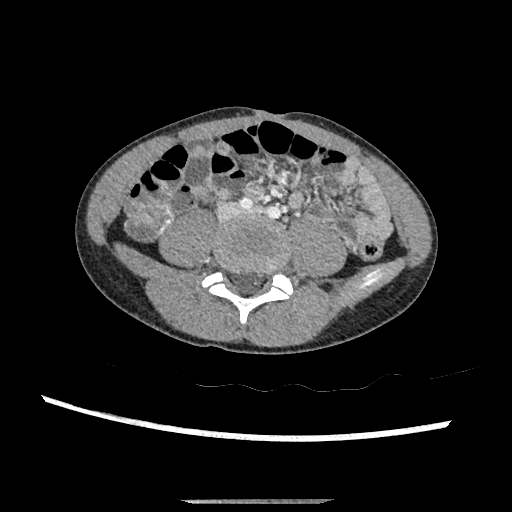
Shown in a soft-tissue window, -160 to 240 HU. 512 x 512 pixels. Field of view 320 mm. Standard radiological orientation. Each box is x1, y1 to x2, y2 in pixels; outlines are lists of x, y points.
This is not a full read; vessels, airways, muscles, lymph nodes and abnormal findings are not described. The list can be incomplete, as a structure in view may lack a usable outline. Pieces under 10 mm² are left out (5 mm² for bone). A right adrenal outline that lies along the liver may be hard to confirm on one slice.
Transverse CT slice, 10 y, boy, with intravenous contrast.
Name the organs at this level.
Small intestine and large intestine.
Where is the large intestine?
Outline [180, 143, 187, 147, 188, 158, 181, 182, 170, 201, 172, 220, 153, 241, 135, 241, 123, 229, 126, 221, 123, 212, 126, 196, 143, 171, 158, 156]; outline [366, 235, 371, 235, 379, 240, 382, 240, 385, 243, 381, 255, 373, 262, 364, 260, 358, 253, 358, 247]; 17.5 cm².
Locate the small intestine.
Outline [263, 120, 277, 121, 314, 142, 358, 160, 375, 177, 388, 202, 393, 228, 390, 235, 382, 239, 367, 232, 352, 252, 330, 224, 288, 206, 289, 194, 300, 190, 298, 175, 286, 169, 269, 169, 253, 180, 266, 189, 265, 195, 257, 201, 246, 196, 211, 201, 174, 218, 172, 199, 182, 184, 189, 160, 185, 142, 216, 136] with a hole [312, 190, 334, 194, 340, 211, 335, 212, 318, 200, 307, 203, 300, 192]; 54.8 cm².
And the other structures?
Bones: outline [218, 272, 222, 275, 222, 279, 221, 281, 217, 281, 212, 284, 215, 285, 222, 283, 229, 291, 241, 298, 254, 298, 267, 293, 273, 286, 273, 277, 277, 274, 281, 274, 289, 280, 292, 286, 292, 292, 286, 299, 265, 301, 258, 304, 248, 312, 245, 322, 242, 323, 239, 318, 239, 309, 231, 300, 210, 292, 209, 289, 211, 287, 209, 285, 206, 287, 202, 285, 203, 280, 207, 276]; x1=364 y1=272 x2=375 y2=285
Skin surface: outline [232, 106, 274, 115, 301, 112, 331, 120, 379, 150, 411, 181, 433, 216, 437, 249, 427, 282, 400, 314, 368, 333, 329, 347, 276, 355, 242, 353, 194, 345, 162, 333, 122, 310, 94, 284, 78, 255, 75, 225, 80, 199, 95, 173, 122, 148, 154, 130, 208, 110]